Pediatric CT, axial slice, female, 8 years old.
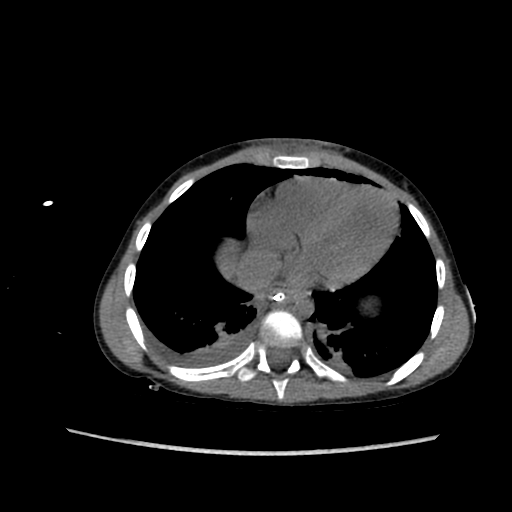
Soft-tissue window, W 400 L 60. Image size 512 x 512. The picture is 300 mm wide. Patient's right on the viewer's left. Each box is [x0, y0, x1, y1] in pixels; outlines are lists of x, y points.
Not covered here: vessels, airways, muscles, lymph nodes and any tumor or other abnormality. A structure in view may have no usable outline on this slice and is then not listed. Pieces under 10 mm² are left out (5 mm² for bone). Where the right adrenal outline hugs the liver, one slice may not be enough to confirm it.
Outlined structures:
[{"structure": "vertebral canal", "location": ["outline 273,348 284,348 290,352 291,360 286,367 278,369 270,365 268,359 268,352"]},
{"structure": "right lung", "location": ["outline 234,164 297,172 260,191 247,209 242,237 221,236 210,256 222,278 250,296 243,303 255,314 236,331 228,331 226,323 219,321 213,326 216,335 213,341 189,351 176,351 151,331 138,311 133,294 136,265 150,230 162,213 193,184"]},
{"structure": "left lung", "location": ["outline 311,168 326,168 328,170 338,170 346,174 358,176 361,178 361,180 357,182 347,181 345,179 339,179 332,175 326,177 323,175 313,175 311,173 307,174 305,172", "outline 402,208 419,227 435,263 435,309 429,330 412,355 386,371 357,375 344,358 344,349 341,346 335,349 328,339 353,330 356,327 352,322 354,319 359,326 378,322 388,311 386,296 377,289 360,291 351,299 349,320 333,329 314,315 315,295 328,294 332,303 339,302 344,296 343,291 362,279 402,236", "[317, 343, 326, 355]"]},
{"structure": "heart", "location": ["outline 298,176 374,186 389,192 397,202 398,224 391,245 363,275 341,288 324,290 283,285 279,280 281,255 274,250 252,247 248,240 248,213 279,183"]},
{"structure": "esophagus", "location": ["outline 277,287 286,288 290,291 291,298 288,302 275,303 269,299 268,295 270,290"]},
{"structure": "left nipple area", "location": ["[403, 178, 409, 191]"]},
{"structure": "bone", "location": ["[124, 264, 135, 295]", "outline 128,309 131,309 136,315 142,332 144,348 138,343 127,322 126,312", "[136, 223, 149, 249]", "[169, 180, 192, 201]", "outline 251,344 253,344 252,357 233,373 225,376 206,380 189,381 177,377 170,370 172,367 205,368 224,364 235,359 245,351", "[239, 369, 253, 381]", "[258, 348, 269, 371]", "outline 275,312 285,312 291,315 299,326 300,335 298,337 282,337 270,325 267,324 266,319 270,314", "outline 281,156 306,158 308,165 302,167 280,167 275,165 274,162 278,157", "[274, 380, 286, 397]", "[288, 360, 299, 372]", "outline 308,348 322,364 338,373 344,379 342,381 338,379 333,379 328,375 318,375 306,359 306,353", "outline 420,353 423,355 422,360 410,373 394,383 388,383 392,379 394,374 405,363 415,355", "[409, 205, 429, 235]", "[431, 306, 443, 337]", "[436, 260, 445, 287]"]},
{"structure": "body surface (skin)", "location": ["outline 256,138 311,138 353,148 400,172 425,197 441,223 475,311 471,344 448,377 409,395 386,401 324,407 273,407 178,395 164,387 153,387 149,379 127,375 108,360 94,331 94,302 102,277 136,213 173,172 193,158 228,144"]}]